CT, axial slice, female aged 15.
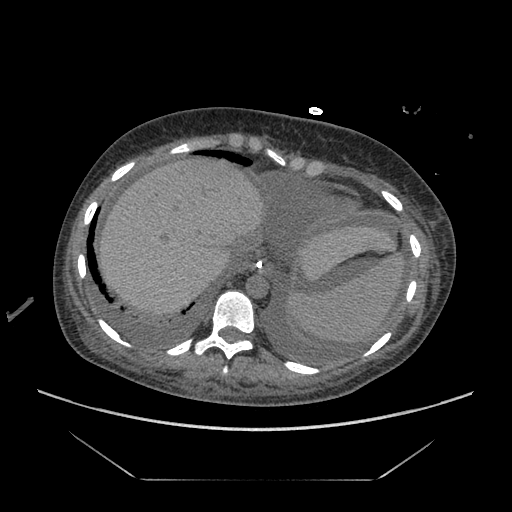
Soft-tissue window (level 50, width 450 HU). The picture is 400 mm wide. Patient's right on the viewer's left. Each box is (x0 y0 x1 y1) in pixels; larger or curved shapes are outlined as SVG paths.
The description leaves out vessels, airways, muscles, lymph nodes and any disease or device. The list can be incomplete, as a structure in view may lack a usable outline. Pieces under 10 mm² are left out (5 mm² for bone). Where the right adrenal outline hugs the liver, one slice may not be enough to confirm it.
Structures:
Spinal canal: outline M228 326H233L240 331V338L237 341L230 342L222 338L220 332L223 328Z
Right lung: outline M94 223L92 231L93 240L91 242V245L93 248L95 261L97 264V271L99 275L98 280H96L92 276L88 266V239L91 226Z; outline M205 151H221L233 153L247 159L249 163L245 165L235 161H231L223 156L219 157L215 155L204 154L203 152Z; 3.9 cm²
Esophagus: outline M257 255H262L269 258L271 262V267L267 273H258L250 268L249 265L251 259Z; 2.1 cm²
Liver: outline M191 158L218 160L238 169L261 199L260 223L231 243L226 266L185 307L175 313L155 314L126 301L111 287L100 258V236L113 205L131 185L158 168Z; outline M353 226H367L382 230L394 242L395 249L393 251L373 249L360 251L337 263L317 279L308 280L302 271L298 258L300 247L312 237L323 232Z; 126.4 cm²
Spleen: outline M396 252L403 254L398 291L382 320L365 337L354 342L319 337L303 329L292 317L289 301L294 294L309 295L340 286Z; 35.2 cm²
Bones: (78 255 85 276); (84 202 96 223); outline M100 321L106 323L126 345L110 337L101 327Z; (112 164 132 179); outline M187 340L189 341V346L187 350L177 355H172L169 353V350Z; (173 144 188 152); outline M227 292H239L248 299L251 304L253 328L247 332L234 325H226L220 328L217 333L224 341L230 344L246 340L251 344V347L249 349L237 351L230 357H227L224 351L215 345L207 347L202 352L197 353V344L209 337L212 333L214 327V311L218 299Z; (269 151 283 164); outline M288 362H295L310 368H314L316 371L314 373H299L289 369L286 365Z; outline M385 334H389V338L387 341L375 351L368 353L367 352L371 347Z; outline M383 192H387L394 196L401 204V208H395L384 197Z; (406 282 415 300); (410 236 420 256)
Skin surface: outline M197 108H245L289 116L314 115L380 142L421 177L449 219L455 243V269L449 293L434 324L410 356L390 371L342 397L304 405L250 407L163 393L104 369L75 351L66 339L56 314L53 272L60 230L78 188L101 155L125 133L155 118Z